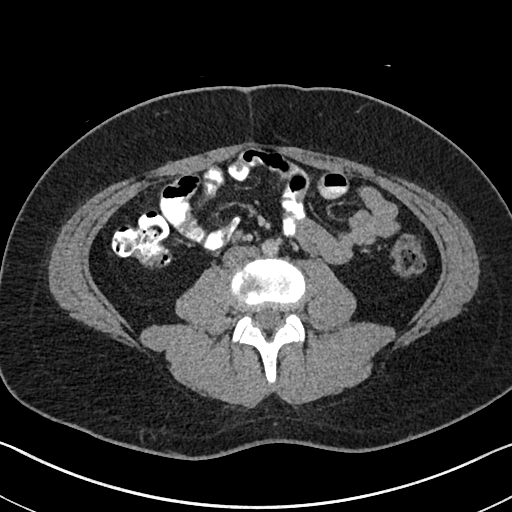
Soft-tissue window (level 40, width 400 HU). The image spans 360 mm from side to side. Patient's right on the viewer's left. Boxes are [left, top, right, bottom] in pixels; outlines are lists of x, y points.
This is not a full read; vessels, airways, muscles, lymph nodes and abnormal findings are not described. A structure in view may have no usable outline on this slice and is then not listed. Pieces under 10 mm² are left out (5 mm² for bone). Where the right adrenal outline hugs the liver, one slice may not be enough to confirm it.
Pediatric CT, axial slice, male aged 13, with contrast.
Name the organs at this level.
Small intestine and large intestine.
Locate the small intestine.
Outline 213,164 220,166 225,171 226,180 216,191 215,198 201,208 196,208 194,204 203,192 201,183 191,195 189,203 197,222 202,229 211,231 220,228 235,215 239,215 241,218 227,243 215,251 208,252 172,227 160,208 159,195 165,184 185,174 200,177; outline 247,148 278,151 307,173 310,182 304,199 304,213 333,236 347,232 348,218 366,207 353,191 365,184 376,187 398,206 399,230 393,237 380,237 375,244 354,245 353,257 344,264 335,265 319,256 310,256 296,241 282,233 280,198 287,181 262,164 253,166 244,181 238,181 228,173 230,161; outline 330,171 338,171 344,174 349,181 349,187 347,191 340,197 328,200 325,199 319,193 317,189 317,183 319,178 324,173.
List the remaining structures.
- Large intestine: outline 147,210 155,210 161,214 169,227 167,246 171,252 171,260 166,266 156,270 147,270 135,259 119,257 112,247 112,236 116,228 120,224 134,225 140,215; outline 401,230 416,234 423,240 423,251 427,259 427,267 420,275 416,277 399,277 396,273 394,265 390,261 391,249
- Bones: outline 265,259 282,260 293,266 301,274 304,282 304,290 296,301 286,303 277,301 247,303 246,298 250,292 259,292 263,289 261,282 252,275 248,275 243,279 236,293 233,291 232,280 235,275 242,272 251,262; outline 291,315 294,315 299,319 303,327 303,338 301,340 284,343 280,346 275,358 275,378 270,381 266,376 264,362 259,350 251,344 235,340 234,331 239,321 247,317 250,319 251,324 259,330 263,338 270,343 277,332 285,325 286,319
- Skin surface: outline 266,84 343,88 392,104 452,141 486,175 511,211 511,390 452,425 386,449 350,453 297,443 265,443 193,461 117,447 50,421 22,405 0,378 0,263 14,222 43,173 89,129 151,98 203,86